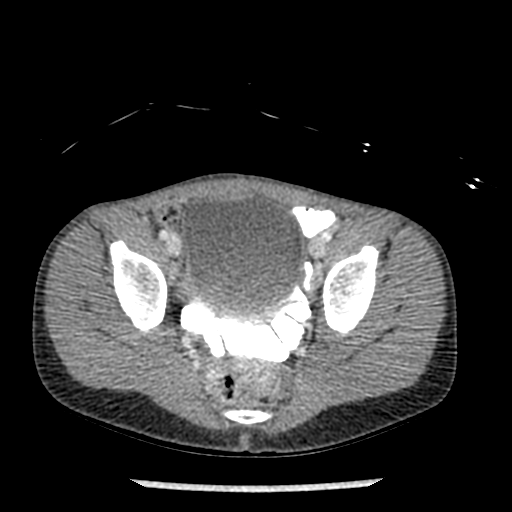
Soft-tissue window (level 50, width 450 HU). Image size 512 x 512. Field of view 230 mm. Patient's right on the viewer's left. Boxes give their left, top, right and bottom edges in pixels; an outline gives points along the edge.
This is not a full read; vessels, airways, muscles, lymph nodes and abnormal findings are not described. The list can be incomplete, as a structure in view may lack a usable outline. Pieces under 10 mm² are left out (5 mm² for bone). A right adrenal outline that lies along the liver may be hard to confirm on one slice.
CT, axial slice, 6 y, girl, with intravenous and oral contrast.
On this slice:
- Small intestine: outline (303, 259) (318, 263) (322, 269) (322, 281) (299, 340) (287, 357) (215, 354) (203, 340) (181, 326) (180, 312) (187, 304) (223, 318) (246, 321) (270, 319) (290, 296); left=294, top=206, right=332, bottom=237
- Large intestine: left=154, top=199, right=180, bottom=225
- Urinary bladder: outline (247, 197) (266, 198) (285, 207) (298, 219) (302, 233) (301, 265) (289, 295) (272, 317) (255, 323) (239, 323) (212, 314) (193, 296) (184, 274) (180, 235) (180, 218) (192, 202) (225, 202)
- Rectum: outline (231, 355) (250, 355) (266, 360) (277, 360) (286, 365) (290, 372) (290, 382) (283, 396) (266, 406) (234, 406) (212, 398) (206, 389) (206, 373) (219, 360)
- Bones: outline (120, 240) (129, 250) (157, 264) (166, 282) (163, 317) (156, 326) (146, 332) (133, 324) (115, 291) (110, 246); left=224, top=409, right=270, bottom=424; outline (365, 245) (373, 246) (378, 252) (374, 290) (363, 317) (343, 335) (331, 328) (325, 319) (322, 297) (324, 281) (335, 262) (358, 253)
- Skin surface: outline (214, 173) (264, 176) (380, 206) (406, 216) (433, 236) (449, 264) (457, 314) (455, 373) (447, 393) (437, 404) (411, 419) (341, 447) (305, 455) (279, 456) (221, 452) (161, 441) (80, 416) (48, 391) (34, 360) (32, 312) (38, 271) (55, 236) (70, 220) (93, 205)